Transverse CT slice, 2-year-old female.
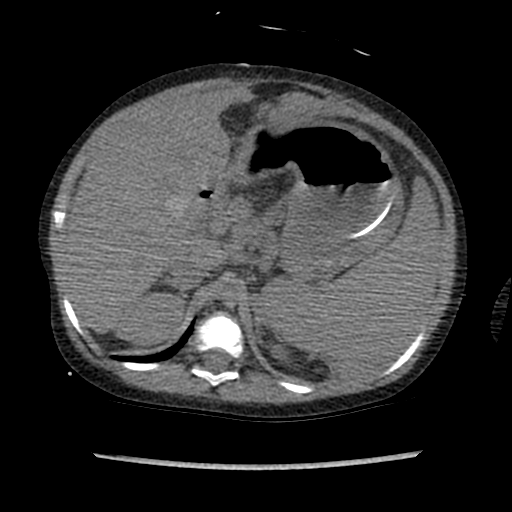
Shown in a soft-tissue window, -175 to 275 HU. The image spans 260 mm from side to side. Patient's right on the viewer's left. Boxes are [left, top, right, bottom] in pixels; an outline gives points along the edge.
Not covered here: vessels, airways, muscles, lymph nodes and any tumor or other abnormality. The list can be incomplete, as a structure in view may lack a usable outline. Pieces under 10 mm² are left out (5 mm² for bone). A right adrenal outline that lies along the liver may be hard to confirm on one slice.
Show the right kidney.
Outline 148,292 179,296 185,301 179,326 165,341 156,345 142,346 116,336 114,330 123,313 139,296; about 7.3 cm² on this slice.
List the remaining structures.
- Spinal canal: outline 211,348 223,351 229,358 228,365 222,371 210,371 204,366 202,362 203,353
- Right lung: outline 188,329 190,331 185,342 170,357 166,359 160,359 156,361 138,361 126,360 122,358 130,356 151,356 154,354 158,354 176,344; about 1.2 cm² on this slice
- Liver: outline 220,85 248,85 256,93 254,99 230,105 219,113 230,141 226,162 229,186 233,193 248,198 252,204 252,212 239,219 233,227 228,262 216,267 181,268 165,273 124,306 110,329 94,331 88,328 70,301 63,267 66,223 74,187 88,149 108,124 148,100 181,90; outline 293,90 312,92 337,100 353,108 357,114 353,117 312,117 279,125 272,124 261,118 260,108 266,100; about 84.1 cm² on this slice
- Spleen: outline 416,174 424,178 431,190 440,233 441,265 429,312 412,342 388,367 369,377 335,383 330,366 321,356 291,343 272,327 262,305 262,287 281,275 308,285 322,286 380,250 404,220; about 45.5 cm² on this slice
- Stomach: outline 320,119 356,126 384,146 399,174 404,209 394,232 373,252 327,279 301,280 283,272 279,263 282,229 288,214 288,192 296,180 294,173 287,169 241,183 235,179 235,169 242,141 254,125 285,127; about 46.4 cm² on this slice
- Left adrenal gland: outline 255,292 260,294 260,306 268,324 281,340 277,340 263,327 261,330 261,337 262,340 268,346 267,348 265,348 261,344 255,333 253,310 250,305 250,297; about 1.6 cm² on this slice
- Left kidney: [271, 344, 289, 361]
- Skeleton: [54, 212, 64, 227]; outline 65,300 71,306 80,331 72,323 66,312 66,308 64,305; [124, 363, 156, 370]; [192, 369, 237, 384]; outline 218,316 228,318 236,324 239,329 240,337 238,343 241,346 241,350 236,356 222,347 214,346 206,349 200,348 200,346 205,344 200,337 200,328 208,320; [281, 382, 310, 392]; outline 420,335 421,339 419,340 418,345 410,356 398,367 390,371 389,370 391,367 406,352
- Outer skin contour: outline 214,63 289,66 333,76 364,88 414,121 443,160 457,191 465,221 465,287 440,349 423,372 395,395 353,409 300,419 269,420 166,408 130,401 99,389 76,373 61,354 52,331 49,289 38,242 40,210 54,171 82,132 117,98 163,74